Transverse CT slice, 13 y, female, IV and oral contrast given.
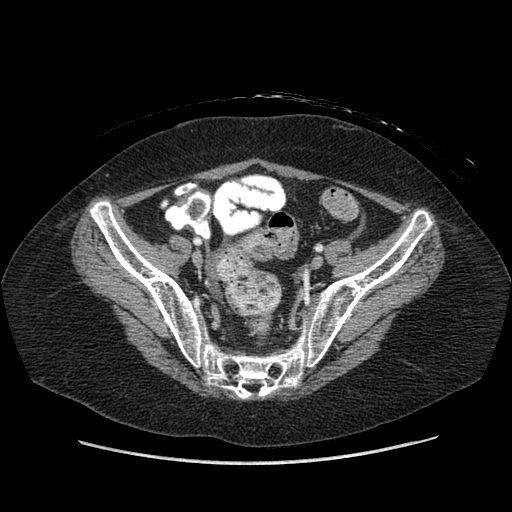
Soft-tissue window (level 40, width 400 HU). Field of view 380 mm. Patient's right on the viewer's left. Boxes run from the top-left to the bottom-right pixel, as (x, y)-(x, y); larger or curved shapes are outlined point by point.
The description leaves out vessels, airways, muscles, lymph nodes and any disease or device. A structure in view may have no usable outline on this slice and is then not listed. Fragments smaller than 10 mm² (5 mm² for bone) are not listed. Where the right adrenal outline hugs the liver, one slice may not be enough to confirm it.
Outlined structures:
| Structure | Location |
|---|---|
| Small intestine | outline (250, 174) (264, 174) (276, 179) (283, 187) (285, 203) (279, 208) (269, 209) (259, 223) (248, 231) (228, 235) (214, 211) (215, 193) (228, 180) |
| Large intestine | outline (189, 181) (200, 183) (211, 194) (212, 211) (209, 217) (211, 237) (208, 251) (206, 250) (206, 243) (201, 236) (188, 229) (183, 228) (177, 231) (166, 219) (164, 213) (158, 206) (166, 194) (175, 187); outline (279, 210) (288, 212) (294, 218) (298, 243) (290, 259) (283, 261) (273, 257) (255, 263) (259, 270) (273, 273) (281, 287) (279, 302) (272, 313) (269, 338) (258, 341) (253, 337) (246, 319) (234, 313) (226, 300) (225, 285) (217, 273) (215, 254) (219, 247) (251, 232) (269, 214); (320, 185)-(358, 220) |
| Bones | outline (99, 202) (109, 204) (114, 219) (137, 252) (170, 277) (191, 304) (201, 338) (198, 367) (183, 353) (147, 287) (117, 260) (90, 211); outline (303, 336) (301, 344) (303, 373) (295, 386) (277, 387) (265, 395) (258, 397) (249, 395) (243, 398) (232, 389) (212, 383) (204, 371) (206, 345) (210, 345) (226, 355) (265, 359) (287, 354) (297, 347) with a hole (230, 360) (236, 362) (239, 369) (236, 374) (228, 378) (223, 366) with a hole (273, 363) (282, 369) (277, 378) (272, 378) (267, 374) with a hole (255, 382) (261, 385) (256, 393) (249, 392) (242, 386) (245, 383); outline (418, 211) (427, 214) (431, 222) (429, 228) (416, 242) (401, 266) (372, 286) (357, 301) (322, 356) (313, 365) (306, 365) (309, 358) (306, 339) (308, 329) (324, 291) (334, 282) (358, 274) (381, 259) (407, 229) |
| Skin surface | outline (305, 113) (329, 114) (365, 126) (403, 148) (447, 188) (497, 251) (510, 274) (510, 292) (491, 354) (473, 384) (403, 419) (357, 435) (296, 447) (247, 449) (207, 437) (169, 437) (141, 431) (107, 419) (33, 379) (12, 332) (2, 297) (1, 277) (22, 240) (62, 197) (127, 147) (174, 124) (210, 116) (259, 117) |